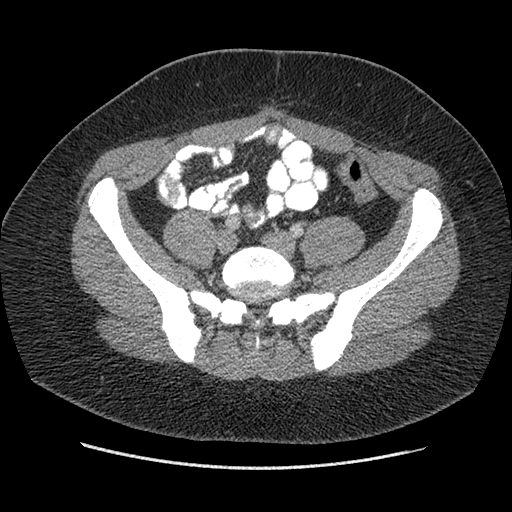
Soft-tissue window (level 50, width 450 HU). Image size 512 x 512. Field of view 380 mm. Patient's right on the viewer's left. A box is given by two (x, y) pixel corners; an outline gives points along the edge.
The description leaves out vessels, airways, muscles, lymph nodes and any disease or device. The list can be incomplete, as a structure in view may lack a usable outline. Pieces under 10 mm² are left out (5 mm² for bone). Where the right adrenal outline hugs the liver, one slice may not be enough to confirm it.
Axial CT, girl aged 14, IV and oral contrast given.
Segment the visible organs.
- Small intestine: outline (269, 124) (279, 124) (302, 139) (316, 165) (327, 175) (327, 184) (311, 209) (284, 210) (257, 227) (248, 227) (237, 216) (217, 215) (192, 208) (174, 210) (161, 201) (156, 191) (156, 179) (179, 150) (191, 145) (233, 144)
- Large intestine: (338, 155)-(376, 201)
- Bones: outline (105, 178) (111, 178) (117, 189) (118, 214) (132, 247) (156, 273) (187, 294) (187, 307) (194, 315) (194, 325) (200, 330) (191, 362) (181, 359) (170, 347) (161, 326) (162, 311) (159, 302) (129, 268) (90, 212) (88, 200) (92, 190); outline (194, 290) (210, 293) (215, 296) (221, 303) (227, 299) (242, 302) (246, 307) (246, 311) (241, 315) (241, 321) (233, 324) (223, 322) (220, 319) (220, 312) (217, 314) (217, 316) (212, 317) (210, 311) (192, 300) (190, 293); (222, 247)-(293, 288); (256, 337)-(259, 345); (267, 290)-(271, 293); outline (326, 292) (331, 293) (334, 296) (334, 299) (324, 309) (314, 311) (303, 321) (298, 322) (294, 318) (292, 318) (286, 324) (276, 324) (273, 321) (273, 317) (268, 315) (272, 304) (283, 299) (287, 298) (290, 301) (295, 301) (299, 296) (304, 294) (323, 294); outline (422, 188) (432, 193) (440, 203) (438, 209) (442, 221) (436, 236) (396, 277) (361, 307) (352, 324) (352, 336) (340, 357) (325, 369) (319, 370) (314, 366) (311, 339) (325, 328) (342, 292) (369, 281) (395, 259) (411, 224) (414, 194)
- Skin surface: outline (228, 48) (332, 52) (374, 62) (418, 86) (451, 114) (483, 149) (499, 179) (510, 218) (510, 293) (487, 363) (472, 390) (462, 399) (426, 419) (370, 439) (332, 445) (272, 445) (187, 441) (129, 429) (63, 401) (34, 381) (18, 349) (1, 293) (0, 240) (4, 215) (46, 155) (95, 110) (169, 62)